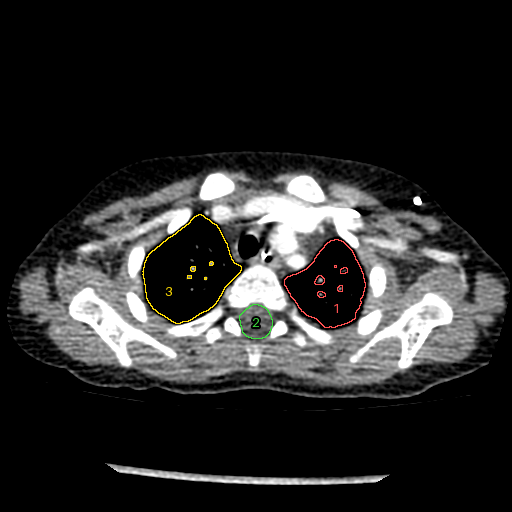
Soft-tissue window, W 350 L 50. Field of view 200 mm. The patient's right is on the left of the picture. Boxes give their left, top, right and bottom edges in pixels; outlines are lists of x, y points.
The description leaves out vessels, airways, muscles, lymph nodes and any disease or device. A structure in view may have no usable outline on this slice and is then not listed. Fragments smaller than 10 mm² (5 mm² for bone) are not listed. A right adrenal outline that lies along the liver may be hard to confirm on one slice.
CT, axial slice, 2 y, female, IV and oral contrast given.
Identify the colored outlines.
1: left lung
2: vertebral canal
3: right lung
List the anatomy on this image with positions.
Vertebral canal: left=239, top=304, right=272, bottom=338. The right lung is at outline (198, 214) (217, 225) (231, 258) (241, 266) (241, 270) (212, 307) (188, 321) (175, 323) (158, 313) (148, 302) (142, 271) (148, 254). The left lung is at outline (334, 239) (343, 241) (352, 250) (363, 273) (365, 287) (354, 319) (335, 327) (324, 327) (315, 318) (301, 311) (284, 285) (284, 279) (305, 269) (324, 245). Esophagus: left=260, top=244, right=278, bottom=267. Bone at outline (85, 288) (90, 288) (123, 322) (168, 347) (175, 353) (175, 356) (171, 357) (142, 340) (129, 338) (125, 343) (125, 350) (131, 361) (128, 365) (122, 364) (116, 352) (101, 338) (93, 327) (85, 321) (75, 319) (70, 314) (69, 307) (73, 298); left=127, top=292, right=146, bottom=321; left=128, top=248, right=144, bottom=277; left=167, top=212, right=189, bottom=232; left=170, top=308, right=221, bottom=336; left=200, top=173, right=233, bottom=199; left=206, top=328, right=220, bottom=342; left=225, top=318, right=240, bottom=334; left=228, top=266, right=285, bottom=309; left=249, top=350, right=259, bottom=365; left=270, top=321, right=286, bottom=337; left=289, top=176, right=322, bottom=201; outline (294, 314) (305, 323) (328, 335) (327, 340) (325, 342) (318, 342) (310, 336) (293, 318); left=296, top=335, right=304, bottom=345; left=334, top=216, right=358, bottom=247; outline (427, 293) (435, 294) (441, 298) (450, 308) (452, 317) (448, 323) (436, 325) (430, 330) (421, 346) (411, 358) (408, 366) (400, 367) (398, 364) (402, 353) (402, 339) (397, 335) (378, 339) (359, 355) (355, 361) (351, 361) (351, 357) (356, 356) (358, 351) (378, 332) (398, 321) (409, 308) (420, 302); left=359, top=310, right=380, bottom=335; left=370, top=267, right=385, bottom=296. Body surface (skin): outline (226, 150) (303, 152) (367, 162) (408, 178) (430, 194) (510, 274) (507, 299) (510, 309) (484, 362) (462, 377) (411, 397) (310, 399) (272, 391) (184, 395) (98, 387) (37, 360) (22, 348) (10, 325) (8, 294) (22, 261) (56, 222) (103, 178) (133, 162) (158, 156).